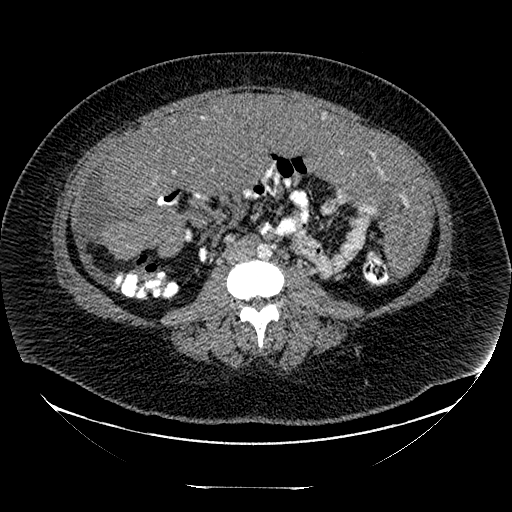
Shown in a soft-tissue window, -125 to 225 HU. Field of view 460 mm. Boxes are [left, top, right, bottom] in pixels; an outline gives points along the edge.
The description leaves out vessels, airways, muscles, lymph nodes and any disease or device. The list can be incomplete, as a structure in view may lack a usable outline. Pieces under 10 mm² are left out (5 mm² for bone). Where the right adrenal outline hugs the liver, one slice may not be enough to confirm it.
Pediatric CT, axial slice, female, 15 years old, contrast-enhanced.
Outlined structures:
- Small intestine: [156, 187, 185, 207]; [184, 226, 192, 242]; [188, 192, 211, 207]; [198, 245, 216, 263]; outline 269,151 288,157 299,154 305,157 308,171 295,186 309,195 308,231 312,238 320,242 329,259 333,258 346,237 345,232 350,229 348,216 358,212 346,203 325,216 319,211 319,204 334,196 337,189 344,188 355,198 379,208 380,212 369,227 361,250 336,275 321,278 310,261 289,250 291,240 288,238 261,238 258,225 264,219 275,227 293,209 288,194 295,188 294,185 288,189 285,187 275,198 268,194 258,199 246,199 241,195 272,163
- Large intestine: [111, 251, 185, 300]; [362, 245, 389, 287]
- Bones: [227, 260, 284, 299]; outline 269,304 276,306 279,315 277,320 271,319 267,323 264,330 264,337 262,340 263,343 261,347 258,344 258,338 255,327 248,320 241,320 240,312 242,307 245,306 253,308 259,312 261,309
- Skin surface: outline 254,50 321,56 375,74 429,108 462,147 489,194 511,256 511,287 500,331 488,362 475,377 437,385 403,405 343,423 297,427 261,423 201,425 142,415 113,405 23,359 2,296 0,239 7,202 36,148 68,111 121,76 184,56